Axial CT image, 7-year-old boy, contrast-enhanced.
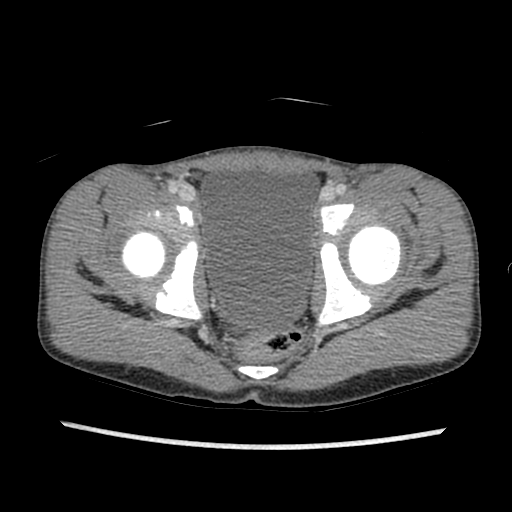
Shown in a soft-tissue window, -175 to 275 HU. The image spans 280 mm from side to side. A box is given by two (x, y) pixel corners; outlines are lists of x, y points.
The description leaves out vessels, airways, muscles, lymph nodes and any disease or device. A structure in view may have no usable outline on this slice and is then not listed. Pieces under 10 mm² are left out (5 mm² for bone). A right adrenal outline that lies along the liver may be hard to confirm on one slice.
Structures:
- Right femoral head: outline (140, 234) (154, 237) (160, 243) (163, 251) (163, 258) (159, 269) (152, 274) (144, 276) (132, 272) (127, 267) (124, 261) (124, 251) (128, 242) (134, 236); about 4.0 cm² on this slice
- Urinary bladder: outline (218, 171) (312, 172) (318, 178) (311, 222) (313, 261) (308, 300) (300, 317) (287, 325) (272, 329) (245, 329) (226, 323) (216, 311) (206, 271) (201, 182) (207, 174); about 48.8 cm² on this slice
- Rectum: outline (290, 327) (302, 328) (306, 333) (306, 339) (300, 348) (286, 359) (274, 363) (256, 364) (243, 363) (237, 361) (233, 357) (232, 351) (234, 345) (241, 337) (247, 334) (271, 332); about 6.2 cm² on this slice
- Left femoral head: outline (371, 227) (382, 228) (390, 232) (396, 238) (399, 246) (399, 260) (395, 273) (379, 283) (368, 283) (358, 277) (350, 263) (349, 252) (352, 240) (359, 232); about 6.9 cm² on this slice
- Other bones: outline (189, 242) (195, 242) (197, 246) (197, 258) (193, 273) (193, 295) (200, 317) (196, 319) (164, 313) (155, 306) (156, 295) (158, 292) (164, 290) (162, 285) (169, 279) (174, 269) (177, 255) (186, 248); (176, 206)-(193, 225); outline (243, 366) (271, 366) (276, 368) (277, 371) (266, 377) (255, 378) (242, 372) (239, 369); outline (325, 242) (332, 243) (337, 248) (340, 265) (348, 280) (362, 294) (369, 297) (368, 301) (371, 306) (362, 314) (321, 324) (319, 318) (325, 303) (326, 283) (320, 251); outline (336, 204) (353, 204) (353, 210) (344, 220) (345, 223) (343, 226) (340, 229) (337, 229) (334, 234) (331, 234) (323, 230) (321, 209) (323, 207)
- Outer skin contour: outline (260, 145) (300, 150) (348, 162) (410, 166) (435, 176) (460, 196) (475, 229) (481, 310) (479, 339) (465, 363) (438, 377) (351, 403) (278, 408) (213, 403) (150, 393) (74, 369) (46, 352) (37, 328) (42, 239) (52, 210) (74, 183) (111, 164) (159, 163) (217, 148)